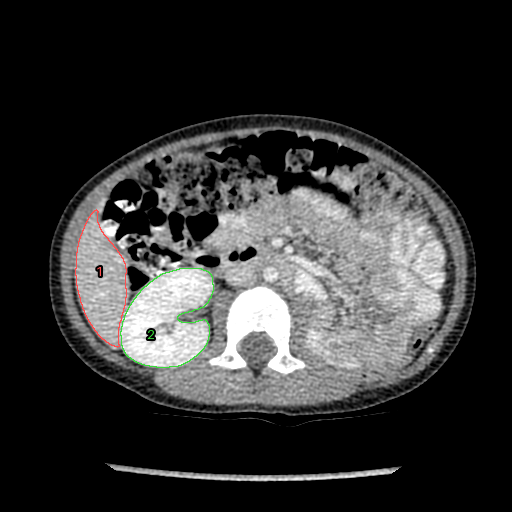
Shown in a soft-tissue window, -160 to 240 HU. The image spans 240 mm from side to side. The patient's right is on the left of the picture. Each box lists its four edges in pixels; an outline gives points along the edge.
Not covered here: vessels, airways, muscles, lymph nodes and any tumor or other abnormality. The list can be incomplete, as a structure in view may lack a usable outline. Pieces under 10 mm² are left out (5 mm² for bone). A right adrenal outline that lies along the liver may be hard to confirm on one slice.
Axial CT, female, 3 years old, with intravenous and oral contrast.
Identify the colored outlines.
1: liver
2: right kidney
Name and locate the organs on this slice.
Liver: outline (96, 209) (101, 230) (123, 258) (126, 268) (126, 297) (118, 328) (117, 347) (102, 339) (88, 321) (76, 285) (78, 241) (88, 217)
Large intestine: outline (273, 129) (331, 138) (367, 154) (414, 186) (427, 202) (429, 212) (414, 213) (402, 209) (378, 193) (372, 196) (366, 209) (356, 211) (347, 202) (315, 186) (301, 183) (284, 195) (276, 194) (221, 213) (218, 228) (194, 244) (186, 217) (175, 209) (159, 206) (149, 214) (149, 226) (183, 260) (150, 276) (132, 292) (128, 258) (101, 222) (101, 210) (113, 185) (133, 175) (142, 162) (152, 156) (169, 152) (197, 154) (251, 132) (259, 135); left=355, top=370, right=380, bottom=385; left=409, top=324, right=434, bottom=353
Right kidney: outline (179, 268) (201, 268) (212, 276) (213, 291) (208, 302) (177, 317) (182, 322) (205, 319) (209, 325) (207, 343) (196, 356) (178, 366) (156, 367) (138, 363) (125, 354) (121, 345) (124, 315) (144, 286) (160, 274)
Small intestine: outline (165, 210) (175, 212) (182, 218) (187, 237) (189, 241) (195, 246) (190, 255) (187, 256) (178, 248) (169, 243) (156, 230) (153, 224) (152, 214) (155, 211); outline (302, 189) (330, 198) (356, 218) (364, 215) (378, 196) (402, 213) (428, 215) (429, 222) (438, 228) (438, 236) (446, 251) (447, 274) (441, 288) (443, 308) (430, 323) (411, 329) (405, 345) (408, 361) (394, 373) (385, 374) (364, 363) (352, 368) (332, 367) (307, 351) (304, 336) (313, 304) (298, 291) (296, 275) (299, 269) (320, 280) (335, 315) (344, 324) (361, 324) (372, 314) (368, 300) (344, 277) (335, 257) (320, 243) (293, 231) (283, 231) (271, 233) (259, 241) (230, 247) (200, 245) (220, 228) (225, 215)
Duodenum: outline (249, 244) (257, 244) (264, 248) (270, 255) (278, 256) (291, 265) (295, 286) (293, 292) (288, 291) (284, 287) (280, 279) (280, 272) (272, 263) (259, 261) (229, 269) (213, 270) (192, 262) (192, 257) (198, 250) (229, 250)
Spinal canal: left=237, top=332, right=277, bottom=366
Bones: outline (256, 287) (270, 289) (286, 305) (290, 318) (287, 342) (289, 354) (303, 362) (303, 367) (287, 373) (272, 369) (268, 364) (277, 353) (277, 346) (264, 329) (248, 332) (236, 344) (236, 351) (245, 362) (243, 367) (231, 368) (209, 362) (221, 356) (226, 348) (228, 341) (226, 326) (232, 303) (242, 292)
Skin surface: outline (238, 115) (309, 117) (358, 130) (394, 148) (418, 165) (441, 186) (457, 207) (474, 250) (473, 304) (465, 329) (451, 354) (433, 375) (413, 390) (373, 407) (333, 414) (289, 416) (185, 411) (156, 404) (101, 376) (77, 356) (64, 338) (51, 304) (49, 255) (57, 224) (75, 193) (109, 164) (155, 138) (199, 122)